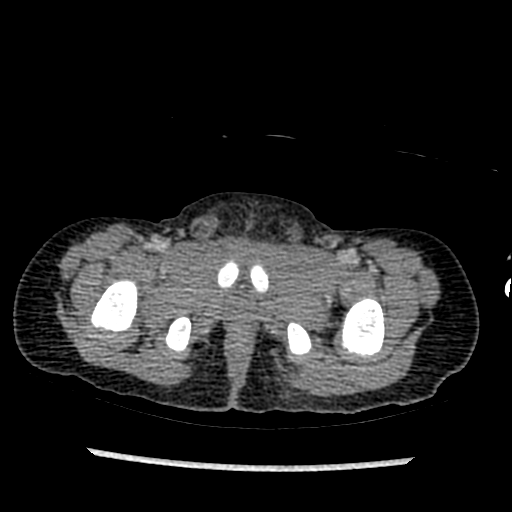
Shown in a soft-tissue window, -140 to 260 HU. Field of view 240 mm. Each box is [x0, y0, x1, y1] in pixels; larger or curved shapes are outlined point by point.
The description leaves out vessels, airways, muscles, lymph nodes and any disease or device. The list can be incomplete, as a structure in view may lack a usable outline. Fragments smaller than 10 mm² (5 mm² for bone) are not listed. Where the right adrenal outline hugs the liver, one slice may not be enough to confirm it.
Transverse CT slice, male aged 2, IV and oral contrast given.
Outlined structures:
Right proximal femur: [92, 281, 136, 331]
Rectum: [227, 316, 253, 333]
Prostate: [231, 291, 255, 314]
Left proximal femur: [343, 299, 383, 353]
Other bones: [166, 317, 190, 350]; [218, 262, 238, 287]; [250, 266, 268, 291]; [287, 323, 310, 354]
Skin surface: outline 222,192 252,192 286,198 337,228 407,228 440,240 463,268 477,305 478,334 466,363 422,401 355,414 316,414 176,409 103,391 77,379 43,371 27,360 14,334 14,299 28,263 51,236 74,222 93,217 165,218 196,200